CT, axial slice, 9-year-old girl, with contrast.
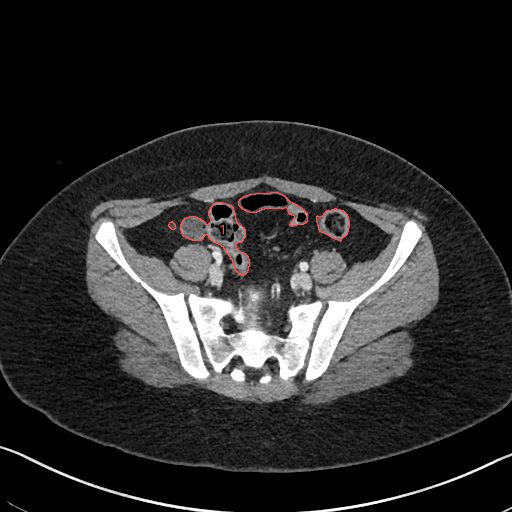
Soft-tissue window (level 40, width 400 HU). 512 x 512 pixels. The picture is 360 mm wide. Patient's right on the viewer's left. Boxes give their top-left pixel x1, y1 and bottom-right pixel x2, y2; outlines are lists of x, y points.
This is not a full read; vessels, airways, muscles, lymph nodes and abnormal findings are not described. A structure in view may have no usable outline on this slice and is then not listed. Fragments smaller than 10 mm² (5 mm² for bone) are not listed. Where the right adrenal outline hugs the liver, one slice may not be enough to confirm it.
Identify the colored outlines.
1: large bowel
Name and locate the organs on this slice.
| Organ or tissue | Where |
|---|---|
| Large bowel | x1=168 y1=221 x2=175 y2=229; outline [215, 202, 231, 205, 236, 221, 245, 229, 245, 237, 235, 245, 249, 259, 248, 270, 243, 275, 234, 269, 232, 260, 223, 247, 213, 242, 206, 234, 200, 240, 192, 240, 183, 236, 181, 233, 180, 224, 186, 217, 195, 216, 207, 224, 210, 221, 208, 211]; outline [270, 192, 278, 192, 284, 195, 291, 202, 301, 207, 307, 213, 307, 221, 303, 224, 291, 226, 289, 224, 294, 216, 292, 214, 289, 214, 285, 207, 282, 209, 265, 208, 256, 212, 249, 212, 242, 209, 238, 205, 239, 199, 243, 196, 255, 193]; outline [334, 208, 343, 210, 347, 214, 349, 220, 347, 234, 340, 241, 319, 231, 316, 221, 317, 215, 321, 216, 326, 210] |
| Bone | outline [105, 222, 110, 222, 113, 225, 124, 259, 143, 282, 155, 291, 166, 295, 183, 294, 188, 320, 195, 332, 203, 365, 208, 373, 204, 378, 193, 376, 182, 365, 166, 319, 156, 299, 96, 239, 100, 226]; outline [191, 294, 218, 299, 231, 305, 231, 310, 219, 320, 225, 335, 253, 329, 281, 340, 287, 339, 292, 329, 289, 313, 292, 308, 320, 302, 321, 307, 306, 338, 308, 346, 302, 366, 295, 374, 284, 379, 280, 376, 280, 362, 274, 355, 268, 356, 256, 367, 248, 365, 241, 355, 235, 353, 217, 371, 210, 361, 196, 325, 188, 300]; x1=231 y1=369 x2=243 y2=381; x1=235 y1=310 x2=243 y2=320; x1=260 y1=375 x2=270 y2=383; outline [410, 221, 418, 227, 421, 234, 409, 255, 388, 280, 366, 296, 354, 308, 327, 367, 318, 376, 307, 379, 306, 372, 312, 346, 322, 318, 329, 307, 328, 302, 348, 302, 367, 291, 387, 269, 396, 252, 404, 226] |
| Body surface (skin) | outline [248, 120, 311, 124, 376, 144, 426, 173, 465, 208, 510, 277, 509, 405, 457, 435, 398, 457, 334, 471, 268, 474, 165, 465, 139, 459, 64, 431, 14, 394, 0, 373, 1, 252, 51, 198, 93, 168, 178, 130] |